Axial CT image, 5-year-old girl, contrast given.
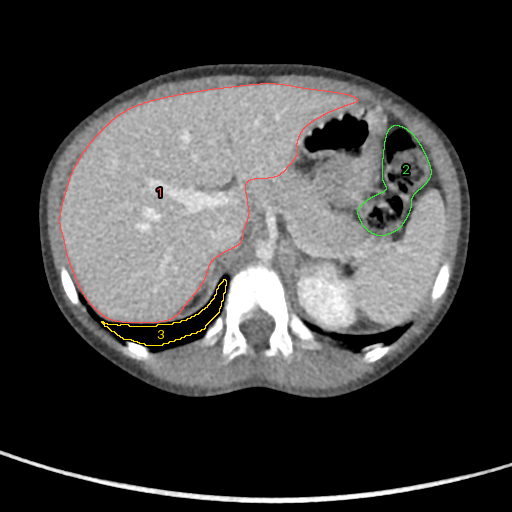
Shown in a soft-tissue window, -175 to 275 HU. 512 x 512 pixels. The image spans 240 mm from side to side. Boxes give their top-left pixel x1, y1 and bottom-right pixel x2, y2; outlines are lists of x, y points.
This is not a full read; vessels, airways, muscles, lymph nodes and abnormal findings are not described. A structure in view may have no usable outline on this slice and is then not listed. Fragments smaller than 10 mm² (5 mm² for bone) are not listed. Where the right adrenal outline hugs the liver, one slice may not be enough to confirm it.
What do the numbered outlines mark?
1: liver
2: large intestine
3: right lung
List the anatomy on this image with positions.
Spinal canal: x1=240 y1=319 x2=272 y2=344. The right lung is at outline [223, 279, 226, 280, 226, 285, 219, 312, 204, 329, 180, 339, 162, 345, 145, 345, 130, 339, 123, 339, 101, 322, 118, 325, 128, 324, 130, 326, 155, 326, 157, 324, 171, 324, 185, 320, 207, 306, 214, 297, 216, 289]. The left lung is at x1=352 y1=330 x2=399 y2=345. Liver at outline [260, 83, 344, 93, 358, 100, 308, 124, 298, 137, 297, 155, 279, 175, 255, 178, 246, 183, 249, 214, 241, 242, 213, 259, 203, 282, 177, 315, 158, 322, 122, 322, 103, 316, 89, 303, 76, 281, 59, 223, 66, 187, 83, 151, 112, 119, 138, 104, 177, 94]. Spleen at outline [432, 189, 439, 192, 446, 224, 444, 247, 432, 287, 424, 302, 407, 319, 392, 324, 376, 323, 360, 309, 351, 277, 366, 258, 399, 245, 414, 206]. Stomach: outline [364, 104, 376, 110, 384, 122, 375, 181, 369, 193, 358, 202, 337, 206, 325, 196, 317, 180, 317, 170, 327, 155, 306, 157, 300, 151, 299, 143, 304, 132, 312, 125, 339, 110]. Pancreas: outline [288, 175, 295, 175, 308, 181, 328, 210, 343, 216, 359, 228, 361, 240, 350, 249, 332, 255, 317, 255, 304, 247, 293, 234, 286, 214, 281, 209, 272, 208, 264, 203, 254, 188, 256, 181, 276, 180]. Large intestine: outline [393, 125, 402, 126, 414, 135, 427, 157, 431, 174, 427, 182, 413, 195, 409, 213, 402, 225, 391, 233, 376, 235, 362, 225, 357, 210, 363, 202, 386, 188, 382, 180, 382, 158, 386, 133]. The left kidney is at outline [323, 262, 334, 265, 351, 287, 357, 312, 356, 320, 351, 325, 338, 328, 329, 327, 315, 320, 300, 306, 298, 300, 299, 270, 303, 266]. The skeleton is at x1=61 y1=269 x2=77 y2=303; x1=128 y1=343 x2=147 y2=358; x1=206 y1=318 x2=222 y2=340; outline [259, 265, 274, 272, 283, 289, 288, 314, 286, 329, 291, 340, 291, 352, 285, 356, 278, 348, 273, 355, 267, 355, 266, 352, 271, 348, 270, 337, 275, 329, 275, 320, 272, 317, 252, 315, 238, 323, 239, 331, 245, 340, 245, 351, 230, 358, 223, 352, 223, 348, 227, 329, 226, 306, 231, 284, 237, 274, 249, 267]; x1=290 y1=316 x2=311 y2=339; x1=365 y1=346 x2=388 y2=361; x1=432 y1=265 x2=448 y2=299. Outer skin contour: outline [243, 63, 324, 66, 378, 82, 412, 102, 439, 126, 453, 146, 465, 174, 470, 205, 467, 253, 461, 281, 449, 309, 430, 336, 402, 363, 372, 383, 342, 395, 306, 398, 248, 389, 191, 397, 163, 391, 121, 369, 89, 344, 65, 317, 48, 284, 40, 244, 39, 199, 48, 164, 66, 135, 104, 102, 150, 78, 193, 66].